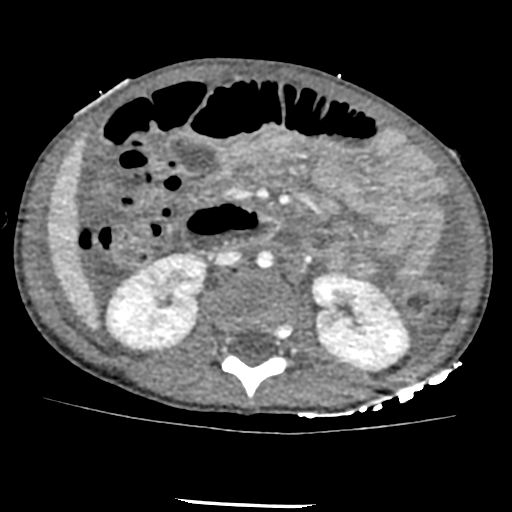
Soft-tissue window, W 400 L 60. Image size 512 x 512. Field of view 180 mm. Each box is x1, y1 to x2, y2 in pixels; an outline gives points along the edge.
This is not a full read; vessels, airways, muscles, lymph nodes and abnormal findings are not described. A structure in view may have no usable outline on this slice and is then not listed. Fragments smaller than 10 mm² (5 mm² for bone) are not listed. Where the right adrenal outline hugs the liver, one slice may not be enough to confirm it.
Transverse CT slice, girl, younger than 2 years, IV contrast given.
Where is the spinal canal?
At x1=237 y1=332 x2=270 y2=360.
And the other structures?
Liver: outline [85, 127, 87, 138, 78, 176, 74, 238, 79, 265, 93, 296, 99, 318, 100, 327, 97, 331, 77, 315, 64, 295, 50, 259, 47, 235, 56, 177, 68, 150]
Gallbladder: x1=101 y1=183 x2=115 y2=200
Duodenum: outline [227, 200, 241, 202, 275, 217, 279, 223, 276, 235, 262, 243, 236, 247, 212, 257, 189, 250, 184, 243, 182, 233, 187, 215, 198, 206]
Small intestine: outline [238, 75, 284, 78, 343, 98, 402, 131, 440, 168, 449, 195, 441, 241, 432, 263, 401, 291, 396, 303, 371, 281, 342, 271, 318, 273, 299, 288, 289, 284, 268, 247, 281, 230, 280, 220, 272, 210, 289, 205, 293, 201, 290, 194, 264, 186, 240, 186, 224, 192, 217, 200, 200, 203, 182, 215, 178, 200, 186, 188, 187, 177, 184, 166, 176, 157, 167, 153, 157, 159, 141, 137, 134, 137, 114, 150, 107, 148, 98, 138, 98, 130, 106, 114, 140, 92, 181, 80]
Large intestine: outline [136, 139, 144, 143, 156, 162, 169, 156, 177, 160, 183, 169, 185, 184, 175, 200, 182, 245, 140, 267, 124, 270, 118, 268, 105, 253, 81, 250, 77, 244, 77, 232, 82, 226, 122, 223, 130, 218, 127, 213, 112, 211, 110, 202, 121, 192, 133, 188, 138, 181, 121, 179, 113, 161, 126, 144]; x1=399 y1=279 x2=452 y2=324
Right kidney: outline [179, 253, 193, 253, 205, 263, 205, 276, 190, 333, 161, 349, 138, 351, 126, 347, 106, 325, 106, 311, 112, 295, 135, 272, 156, 260]
Left kidney: outline [327, 273, 359, 278, 378, 288, 389, 299, 409, 334, 407, 350, 392, 365, 380, 371, 369, 371, 323, 348, 316, 335, 316, 321, 321, 308, 314, 299, 312, 284, 317, 277]
Bones: outline [231, 355, 236, 357, 249, 367, 258, 366, 273, 357, 280, 357, 284, 359, 286, 365, 282, 372, 268, 376, 262, 380, 253, 394, 249, 396, 241, 381, 234, 374, 224, 371, 222, 369, 223, 361]; x1=276 y1=326 x2=291 y2=337
Skin surface: outline [207, 58, 274, 61, 335, 76, 400, 109, 460, 156, 487, 217, 492, 243, 492, 276, 477, 330, 458, 363, 440, 381, 409, 397, 343, 417, 316, 419, 194, 412, 151, 401, 91, 375, 63, 357, 39, 332, 22, 301, 13, 262, 16, 215, 24, 186, 37, 159, 72, 117, 107, 92, 141, 76]